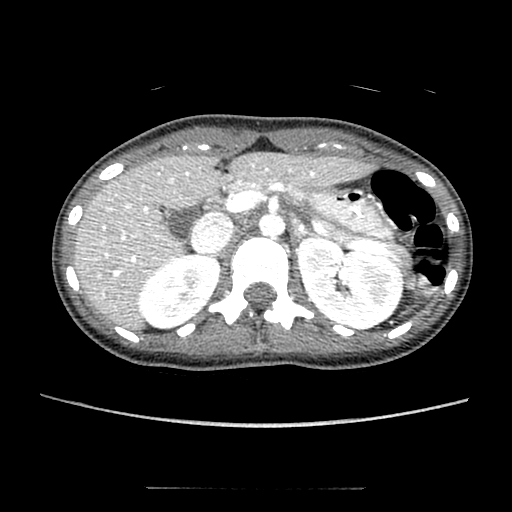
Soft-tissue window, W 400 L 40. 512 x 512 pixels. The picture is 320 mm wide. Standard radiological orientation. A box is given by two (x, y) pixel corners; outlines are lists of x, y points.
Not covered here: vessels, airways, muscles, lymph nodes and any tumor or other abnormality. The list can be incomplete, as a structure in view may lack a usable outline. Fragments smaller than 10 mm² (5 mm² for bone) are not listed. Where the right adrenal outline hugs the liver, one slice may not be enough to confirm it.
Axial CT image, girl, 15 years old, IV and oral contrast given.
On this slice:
- Liver: outline (252, 152) (343, 157) (375, 164) (378, 168) (353, 179) (309, 186) (289, 186) (278, 180) (229, 179) (196, 203) (163, 212) (162, 226) (174, 239) (183, 243) (184, 250) (157, 265) (140, 285) (135, 303) (144, 322) (143, 329) (131, 330) (112, 322) (88, 300) (80, 287) (73, 252) (86, 208) (100, 188) (124, 172) (157, 158) (210, 156) (218, 159) (213, 166) (216, 170) (227, 172) (232, 160)
- Right kidney: outline (185, 255) (209, 257) (218, 262) (219, 274) (215, 287) (203, 306) (187, 320) (170, 327) (155, 325) (140, 310) (138, 304) (140, 291) (157, 269) (174, 258)
- Duodenum: (166, 205)-(201, 239)
- Pancreas: (227, 181)-(262, 192); outline (322, 222) (346, 234) (354, 236) (355, 238) (347, 243) (338, 244) (330, 237) (329, 229); outline (384, 242) (402, 246) (409, 253) (412, 260) (411, 265) (415, 277) (415, 285) (412, 288) (408, 289) (406, 287) (404, 273) (400, 267) (398, 260) (386, 247)
- Spinal canal: (245, 280)-(276, 307)
- Stomach: outline (327, 188) (358, 189) (364, 192) (392, 228) (395, 240) (384, 240) (348, 231) (311, 212) (300, 201) (299, 192)
- Left kidney: outline (310, 237) (325, 238) (345, 252) (379, 254) (397, 266) (403, 281) (401, 296) (383, 321) (367, 329) (356, 329) (329, 318) (315, 305) (306, 291) (298, 256) (301, 242)
- Large intestine: outline (387, 166) (398, 168) (415, 178) (430, 192) (437, 204) (446, 235) (448, 263) (442, 285) (432, 294) (420, 290) (414, 255) (402, 241) (368, 186) (366, 179)
- Bones: (66, 267)-(78, 289); (68, 206)-(81, 223); (100, 164)-(122, 179); (116, 327)-(137, 341); (178, 324)-(194, 336); (200, 144)-(207, 149); outline (254, 238) (270, 239) (287, 257) (287, 293) (294, 303) (310, 311) (312, 317) (297, 315) (289, 328) (267, 320) (264, 313) (272, 307) (277, 294) (265, 281) (253, 282) (244, 290) (243, 297) (247, 304) (232, 322) (228, 323) (219, 311) (210, 311) (210, 306) (221, 301) (232, 288) (232, 260) (235, 253); (334, 324)-(352, 335); (388, 322)-(410, 337); (417, 172)-(434, 186); (444, 270)-(457, 292); (447, 213)-(458, 231)
- Skin surface: outline (200, 114) (313, 116) (344, 120) (384, 134) (429, 161) (460, 198) (469, 220) (473, 247) (469, 284) (443, 327) (404, 357) (357, 369) (276, 365) (186, 371) (130, 363) (93, 341) (68, 313) (54, 280) (52, 242) (60, 209) (76, 182) (105, 154) (155, 126)